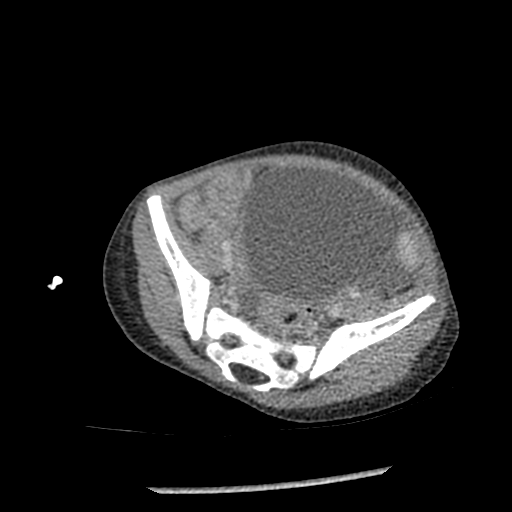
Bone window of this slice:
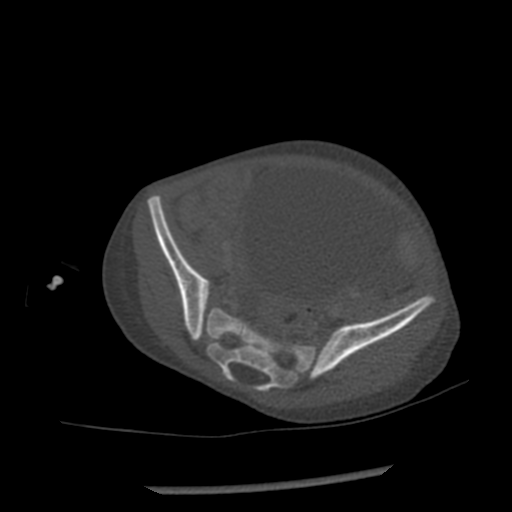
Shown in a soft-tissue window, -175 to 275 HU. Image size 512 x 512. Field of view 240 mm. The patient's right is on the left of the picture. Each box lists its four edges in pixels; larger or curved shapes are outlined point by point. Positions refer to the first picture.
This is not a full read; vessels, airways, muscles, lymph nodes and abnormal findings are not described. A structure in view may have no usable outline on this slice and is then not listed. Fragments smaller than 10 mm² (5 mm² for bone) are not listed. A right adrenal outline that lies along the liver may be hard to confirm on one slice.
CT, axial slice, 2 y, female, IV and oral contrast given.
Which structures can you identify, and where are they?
- Urinary bladder: outline (277, 168) (303, 168) (338, 174) (380, 198) (393, 214) (398, 231) (395, 252) (386, 271) (341, 293) (319, 299) (294, 299) (264, 288) (248, 264) (242, 224) (254, 183) (264, 173)
- Rectum: left=256, top=294, right=313, bottom=336
- Skeleton: outline (152, 195) (160, 197) (167, 224) (182, 255) (195, 270) (209, 281) (202, 333) (196, 340) (191, 337) (184, 324) (176, 280) (156, 239) (147, 203) (148, 198); outline (426, 295) (434, 300) (399, 330) (359, 349) (316, 377) (310, 378) (310, 369) (299, 371) (298, 378) (287, 387) (257, 390) (255, 386) (268, 383) (270, 377) (235, 361) (227, 365) (234, 378) (231, 381) (206, 351) (208, 344) (213, 342) (224, 350) (244, 345) (241, 338) (232, 332) (223, 333) (217, 339) (207, 334) (207, 315) (212, 308) (219, 308) (260, 336) (279, 344) (281, 347) (271, 354) (272, 359) (282, 370) (295, 372) (298, 358) (290, 351) (294, 346) (314, 346) (318, 353) (341, 326) (382, 317)
- Outer skin contour: outline (288, 141) (326, 142) (374, 160) (407, 189) (431, 228) (455, 303) (458, 332) (439, 373) (417, 394) (398, 405) (334, 421) (302, 423) (279, 419) (153, 359) (130, 341) (108, 305) (103, 285) (106, 250) (126, 208) (143, 189) (169, 176) (233, 154)